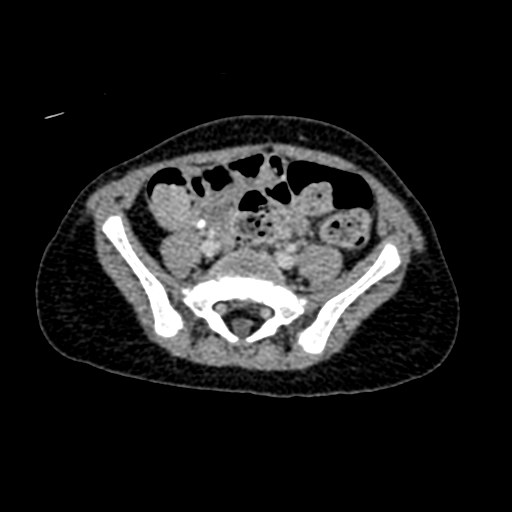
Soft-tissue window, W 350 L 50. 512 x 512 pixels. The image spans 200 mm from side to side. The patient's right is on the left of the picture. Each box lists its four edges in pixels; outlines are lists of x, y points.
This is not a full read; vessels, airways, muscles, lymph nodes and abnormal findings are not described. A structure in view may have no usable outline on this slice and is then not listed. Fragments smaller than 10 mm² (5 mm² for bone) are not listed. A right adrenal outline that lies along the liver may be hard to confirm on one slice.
Axial CT, girl under 2 years old, with intravenous and oral contrast.
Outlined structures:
Small intestine: outline (260, 150) (288, 158) (283, 176) (292, 196) (291, 203) (277, 203) (260, 188) (245, 187) (233, 205) (227, 228) (222, 232) (207, 227) (172, 231) (163, 227) (151, 213) (144, 190) (147, 178) (154, 171) (166, 166) (206, 164)
Large intestine: outline (296, 158) (347, 168) (370, 182) (375, 203) (371, 211) (369, 236) (362, 248) (351, 249) (322, 241) (318, 228) (328, 217) (326, 215) (309, 215) (307, 231) (302, 235) (293, 233) (258, 245) (241, 245) (232, 238) (229, 232) (232, 213) (246, 189) (260, 190) (278, 206) (289, 207) (294, 203) (286, 178) (286, 166)
Bones: outline (112, 216) (118, 216) (120, 218) (131, 249) (145, 268) (161, 284) (170, 306) (180, 317) (182, 326) (173, 335) (163, 336) (155, 330) (155, 319) (150, 299) (140, 278) (104, 232) (102, 228); outline (225, 276) (254, 278) (281, 286) (298, 300) (305, 301) (302, 306) (303, 311) (288, 323) (280, 324) (272, 334) (248, 341) (247, 338) (276, 314) (275, 310) (262, 301) (250, 297) (217, 300) (210, 307) (219, 315) (227, 330) (237, 338) (232, 342) (214, 330) (204, 317) (196, 314) (184, 301) (187, 296) (183, 292) (185, 289) (191, 291) (197, 285) (210, 280) (218, 281); outline (387, 244) (394, 246) (397, 252) (399, 258) (397, 266) (369, 285) (344, 308) (330, 330) (323, 348) (319, 352) (311, 353) (306, 351) (299, 343) (300, 335) (316, 320) (321, 309) (329, 300) (352, 286) (368, 271)
Skin surface: outline (241, 114) (295, 115) (339, 126) (379, 153) (414, 194) (433, 224) (459, 302) (455, 340) (447, 356) (433, 370) (411, 381) (370, 392) (269, 397) (189, 389) (126, 377) (75, 361) (50, 344) (37, 316) (36, 278) (44, 250) (77, 195) (105, 170) (182, 130) (216, 118)